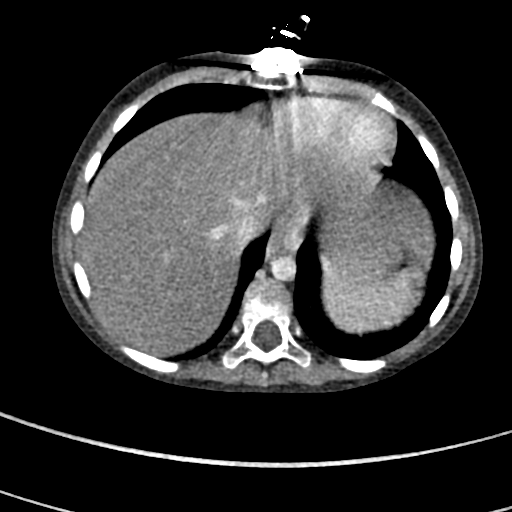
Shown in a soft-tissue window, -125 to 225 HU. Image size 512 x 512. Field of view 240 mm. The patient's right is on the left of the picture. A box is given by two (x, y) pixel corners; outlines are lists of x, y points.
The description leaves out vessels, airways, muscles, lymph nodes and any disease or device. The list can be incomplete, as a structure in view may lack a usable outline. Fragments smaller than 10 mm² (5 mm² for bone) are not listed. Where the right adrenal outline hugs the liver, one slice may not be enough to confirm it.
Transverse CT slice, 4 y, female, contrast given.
Outlined structures:
Vertebral canal: (252, 320)-(281, 349)
Right lung: outline (189, 84) (238, 86) (256, 90) (260, 95) (256, 99) (232, 109) (201, 109) (172, 115) (131, 136) (109, 154) (107, 152) (116, 135) (153, 98) (179, 86); outline (236, 302) (237, 304) (232, 318) (228, 321) (228, 325) (224, 331) (221, 334) (218, 334) (225, 320) (228, 317) (231, 308); outline (256, 243) (258, 243) (259, 248) (262, 250) (261, 261) (253, 272) (251, 278) (246, 285) (241, 289) (244, 256) (246, 251) (253, 244)
Left lung: outline (401, 123) (429, 161) (449, 214) (451, 243) (447, 281) (423, 326) (402, 345) (366, 359) (342, 357) (321, 347) (307, 333) (296, 314) (294, 294) (298, 257) (305, 244) (317, 262) (316, 278) (306, 291) (305, 303) (309, 314) (335, 332) (360, 340) (403, 329) (434, 292) (431, 284) (439, 277) (435, 266) (444, 236) (440, 216) (424, 194) (388, 174) (394, 167)
Heart: outline (291, 93) (351, 100) (379, 108) (396, 124) (393, 153) (379, 163) (366, 163) (279, 135) (273, 128) (271, 101) (276, 96)
Esophagus: (274, 224)-(298, 248)
Liver: outline (255, 102) (268, 105) (271, 129) (276, 135) (367, 164) (406, 187) (424, 207) (431, 221) (434, 241) (429, 267) (425, 269) (410, 263) (400, 245) (390, 240) (323, 247) (320, 244) (322, 214) (312, 201) (300, 199) (275, 214) (266, 228) (242, 247) (225, 310) (204, 341) (168, 356) (139, 351) (120, 341) (109, 329) (84, 267) (83, 225) (94, 182) (111, 156) (162, 122) (193, 113) (232, 114)
Spleen: outline (409, 269) (413, 269) (417, 277) (416, 301) (397, 322) (377, 329) (351, 331) (339, 326) (331, 317) (323, 290) (323, 277) (326, 272) (336, 273) (350, 288) (363, 289) (391, 282)
Stomach: outline (378, 241) (396, 244) (401, 251) (402, 260) (393, 276) (386, 281) (367, 286) (354, 287) (347, 284) (336, 268) (334, 249)
Bone: (71, 203)-(83, 232); (74, 263)-(89, 296); (85, 152)-(100, 180); (113, 105)-(137, 131); outline (124, 348) (129, 348) (164, 362) (175, 364) (177, 367) (173, 371) (160, 371) (153, 369) (132, 358) (125, 352); outline (257, 297) (266, 306) (277, 304) (280, 313) (288, 318) (287, 330) (289, 334) (298, 346) (309, 353) (310, 360) (307, 367) (303, 367) (294, 359) (285, 356) (271, 361) (246, 357) (234, 367) (227, 367) (224, 364) (224, 353) (235, 346) (245, 332) (243, 317) (247, 311) (246, 304) (249, 304) (251, 300) with a hole (264, 319) (272, 320) (278, 326) (282, 336) (282, 342) (268, 352) (264, 352) (251, 341) (255, 326); (243, 71)-(295, 90); (341, 359)-(384, 372); (372, 93)-(393, 112); (419, 136)-(438, 167); (430, 296)-(448, 325); (445, 187)-(458, 218); (450, 239)-(461, 269)
Body surface (skin): outline (272, 47) (289, 48) (312, 58) (345, 60) (374, 68) (403, 85) (432, 113) (461, 164) (479, 217) (482, 266) (475, 299) (461, 325) (442, 345) (400, 371) (360, 387) (315, 394) (244, 394) (193, 389) (158, 381) (103, 352) (83, 333) (66, 309) (52, 263) (52, 224) (60, 189) (92, 124) (110, 100) (134, 78) (158, 64) (183, 56) (206, 52) (240, 56)